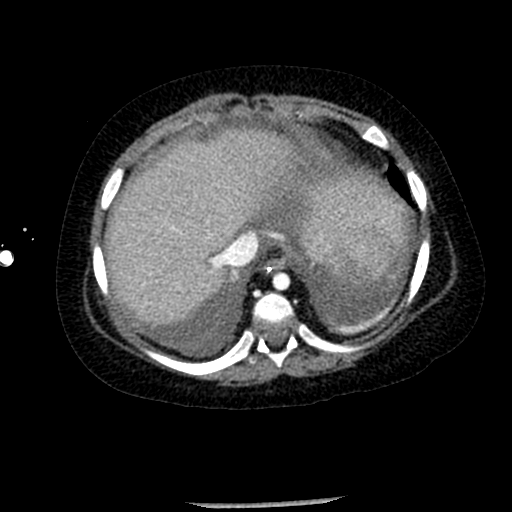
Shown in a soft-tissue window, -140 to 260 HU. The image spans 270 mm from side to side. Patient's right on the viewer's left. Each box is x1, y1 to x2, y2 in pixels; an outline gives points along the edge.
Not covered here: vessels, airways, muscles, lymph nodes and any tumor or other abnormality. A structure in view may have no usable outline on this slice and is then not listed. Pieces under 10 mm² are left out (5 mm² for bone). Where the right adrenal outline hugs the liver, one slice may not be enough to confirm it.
Axial CT, boy, 2 years old, IV contrast given.
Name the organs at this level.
Spinal canal, left lung, heart, esophagus, liver and spleen.
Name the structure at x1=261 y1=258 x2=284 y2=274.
Esophagus.
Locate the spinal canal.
At x1=267 y1=327 x2=287 y2=347.
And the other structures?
Left lung: outline [391, 164, 393, 164, 400, 171, 405, 180, 409, 191, 408, 200, 402, 197, 393, 188, 388, 180, 387, 172]
Heart: x1=297 y1=136 x2=338 y2=166
Liver: outline [234, 129, 267, 130, 290, 139, 307, 164, 303, 186, 295, 197, 246, 221, 226, 247, 205, 258, 203, 268, 207, 274, 213, 275, 222, 268, 227, 269, 227, 274, 216, 291, 189, 317, 161, 325, 138, 321, 121, 307, 109, 284, 105, 241, 112, 217, 134, 178, 171, 148, 184, 141, 206, 140, 218, 132]; outline [354, 172, 377, 180, 401, 205, 409, 225, 408, 243, 401, 247, 383, 233, 369, 234, 346, 245, 321, 265, 308, 258, 300, 247, 300, 235, 312, 195, 324, 181]
Spleen: outline [375, 235, 386, 237, 400, 251, 386, 271, 374, 283, 365, 288, 353, 287, 338, 280, 326, 270, 325, 265, 330, 258, 351, 244]
Bones: x1=93 y1=247 x2=107 y2=292; outline [118, 169, 121, 171, 119, 185, 111, 201, 104, 208, 102, 207, 101, 202, 104, 189, 112, 175]; outline [245, 332, 250, 332, 253, 338, 247, 349, 247, 354, 241, 359, 224, 368, 206, 374, 191, 374, 170, 367, 157, 360, 149, 353, 150, 352, 158, 354, 171, 360, 183, 363, 195, 364, 210, 362, 226, 354, 241, 339]; x1=254 y1=294 x2=291 y2=321; x1=258 y1=339 x2=268 y2=353; outline [291, 337, 293, 337, 296, 341, 296, 346, 293, 347, 286, 354, 282, 359, 280, 365, 278, 365, 269, 354, 280, 354, 284, 352, 287, 349, 287, 345]; outline [302, 325, 315, 337, 327, 343, 353, 349, 350, 351, 330, 351, 312, 345, 300, 334, 299, 328]; x1=363 y1=126 x2=386 y2=146; outline [409, 172, 413, 172, 417, 176, 425, 190, 426, 200, 423, 209, 419, 206, 411, 190, 410, 183, 408, 180]; outline [424, 242, 426, 242, 428, 246, 428, 260, 426, 269, 416, 292, 409, 300, 412, 278, 414, 275, 418, 255]
Skin surface: outline [259, 64, 310, 66, 353, 74, 390, 93, 423, 124, 451, 170, 481, 250, 485, 289, 477, 320, 455, 348, 412, 377, 378, 389, 308, 405, 211, 409, 154, 401, 119, 391, 96, 377, 78, 358, 64, 332, 56, 301, 58, 243, 68, 197, 80, 163, 108, 119, 140, 94, 192, 73]